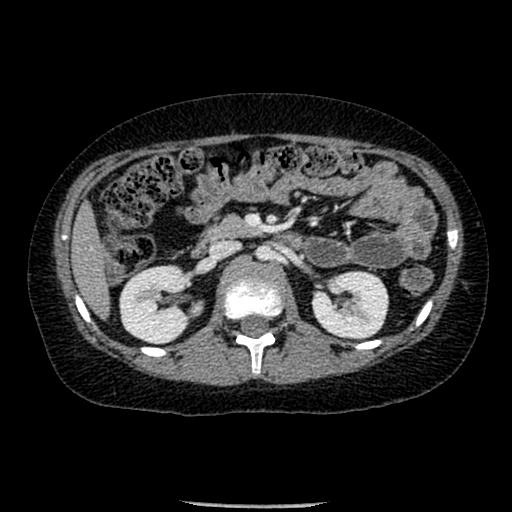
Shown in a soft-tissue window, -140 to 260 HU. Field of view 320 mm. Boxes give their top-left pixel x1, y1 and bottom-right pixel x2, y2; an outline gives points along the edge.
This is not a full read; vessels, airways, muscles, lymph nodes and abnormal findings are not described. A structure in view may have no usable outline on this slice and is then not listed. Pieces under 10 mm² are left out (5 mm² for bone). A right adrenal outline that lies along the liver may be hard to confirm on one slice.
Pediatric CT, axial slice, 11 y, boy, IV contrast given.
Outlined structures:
Liver: outline [84, 199, 89, 202, 92, 211, 105, 271, 109, 296, 107, 320, 100, 318, 83, 296, 74, 276, 71, 263, 71, 239, 74, 222]
Large intestine: outline [186, 148, 201, 150, 204, 159, 182, 180, 181, 192, 162, 205, 151, 222, 149, 234, 157, 247, 154, 258, 122, 281, 110, 284, 104, 252, 107, 225, 101, 208, 104, 192, 128, 166, 157, 154]; outline [283, 143, 298, 145, 327, 144, 339, 150, 354, 152, 358, 159, 359, 168, 352, 174, 340, 171, 330, 175, 313, 176, 299, 168, 285, 172, 266, 165, 241, 164, 234, 153, 239, 148, 262, 148]; x1=398 y1=263 x2=434 y2=295
Right kidney: outline [158, 266, 178, 267, 184, 277, 178, 291, 187, 300, 200, 300, 203, 303, 200, 313, 179, 336, 159, 344, 131, 335, 124, 328, 119, 314, 119, 298, 124, 285, 136, 274]
Small intestine: outline [213, 154, 220, 154, 227, 160, 230, 175, 240, 169, 262, 168, 273, 175, 299, 173, 319, 180, 339, 175, 349, 179, 381, 160, 392, 162, 397, 168, 397, 175, 404, 175, 408, 185, 414, 184, 424, 190, 435, 208, 437, 223, 431, 249, 424, 259, 408, 257, 390, 268, 369, 267, 352, 261, 334, 267, 319, 267, 281, 237, 284, 231, 291, 230, 349, 245, 369, 232, 397, 227, 398, 224, 392, 221, 350, 215, 350, 208, 362, 195, 360, 192, 336, 197, 294, 187, 287, 193, 291, 201, 288, 205, 230, 199, 206, 222, 188, 222, 180, 211, 191, 205, 189, 193, 196, 185, 195, 176, 204, 171, 208, 157]
Duodenum: x1=191 y1=235 x2=208 y2=258
Pancreas: outline [233, 212, 259, 233, 257, 235, 250, 235, 243, 238, 227, 239, 214, 239, 207, 235, 208, 231, 217, 226, 226, 216]
Spinal canal: x1=241 y1=318 x2=268 y2=336
Left kidney: outline [346, 271, 365, 271, 375, 275, 387, 292, 388, 302, 383, 322, 375, 333, 366, 338, 350, 339, 331, 333, 320, 325, 314, 315, 312, 301, 315, 292, 329, 290, 332, 278]
Bones: x1=76 y1=298 x2=89 y2=319; x1=143 y1=348 x2=163 y2=355; x1=226 y1=282 x2=277 y2=317; outline [267, 333, 272, 335, 273, 341, 262, 348, 259, 370, 255, 372, 252, 368, 252, 357, 249, 348, 246, 345, 239, 343, 237, 341, 237, 338, 239, 336, 246, 336, 257, 339]; x1=358 y1=340 x2=379 y2=349; x1=417 y1=303 x2=431 y2=323; x1=448 y1=230 x2=457 y2=245
Skin surface: outline [239, 92, 313, 94, 374, 108, 418, 130, 458, 169, 483, 220, 489, 280, 485, 313, 477, 337, 458, 369, 440, 385, 406, 401, 346, 413, 186, 416, 98, 405, 74, 393, 59, 378, 42, 342, 27, 285, 30, 239, 49, 190, 70, 162, 112, 127, 167, 104]